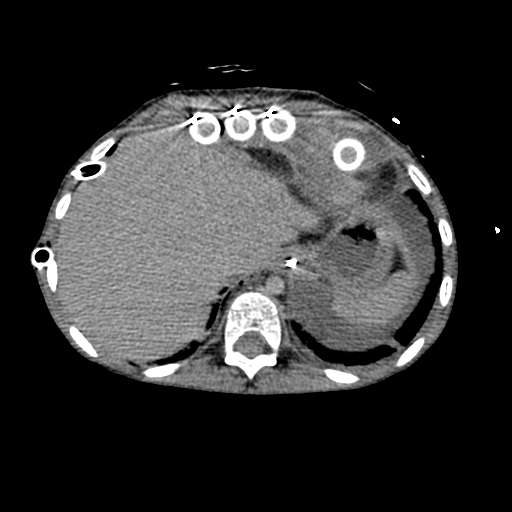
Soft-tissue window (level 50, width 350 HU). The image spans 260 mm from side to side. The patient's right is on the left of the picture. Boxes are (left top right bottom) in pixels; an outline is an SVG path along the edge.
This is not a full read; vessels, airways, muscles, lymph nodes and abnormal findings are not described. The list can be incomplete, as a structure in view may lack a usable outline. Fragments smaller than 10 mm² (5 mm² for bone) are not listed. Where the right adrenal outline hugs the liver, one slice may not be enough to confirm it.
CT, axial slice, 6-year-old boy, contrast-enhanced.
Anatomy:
Spinal canal: (236 332 265 357)
Right lung: (175 351 189 357)
Left lung: outline M409 191L416 192L425 203L435 224L440 246L441 280L426 321L407 345L399 347L391 355L374 363L345 366L323 361L297 336L292 326L293 322L300 323L335 348L364 349L390 342L393 332L417 301L433 269L434 251L426 220L410 204L407 198Z
Heart: outline M274 106L320 116L364 135L379 148V165L358 184L331 196L325 194L286 151L260 138V114Z
Esophagus: (267 245 306 275)
Liver: outline M171 125L182 126L188 137L199 146L226 144L251 158L302 204L319 211L325 226L317 235L281 243L259 266L221 286L211 299L202 327L189 343L161 359L137 360L101 347L70 309L60 287L58 239L62 221L79 187L105 172L118 146L138 134Z
Spleen: outline M395 274H404L409 278V289L401 307L387 322L376 326L362 327L344 320L333 309L331 302L336 296L346 298L364 296L379 288Z
Stomach: outline M362 207L381 213L395 238V250L389 268L376 286L360 293H351L332 283L309 263V253L310 247L318 244L330 229Z
Bones: (46 260 57 290); (56 194 70 218); (70 326 96 356); (91 139 113 161); (145 364 178 377); outline M247 293H258L266 297L275 306V316L279 326V343L276 348L272 347L257 329L244 331L232 344L231 350L233 352H238L248 359H253L262 354L271 355L277 353L276 362L273 365H263L251 377L238 365L228 364L225 361L228 311L238 297Z; (325 369 357 383); (398 338 423 365); (409 166 430 193); (439 220 451 245); (440 276 452 305)
Skin surface: outline M240 86L310 90L365 114L402 141L419 159L435 184L447 209L455 239V292L441 332L403 370L364 387L316 393L253 395L164 386L130 379L90 361L68 342L53 320L38 284L34 261L46 215L68 171L99 138L152 98L180 89Z